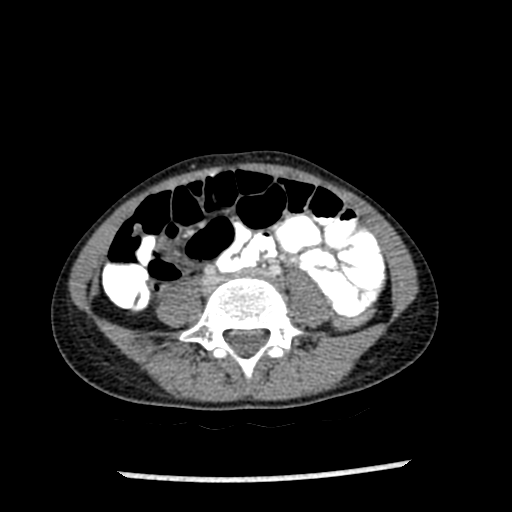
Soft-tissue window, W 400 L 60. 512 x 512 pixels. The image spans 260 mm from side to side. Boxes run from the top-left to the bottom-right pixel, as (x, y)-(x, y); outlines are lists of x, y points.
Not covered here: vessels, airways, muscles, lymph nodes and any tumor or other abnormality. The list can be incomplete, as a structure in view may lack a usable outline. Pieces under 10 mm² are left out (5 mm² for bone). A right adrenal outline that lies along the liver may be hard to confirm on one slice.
CT, axial slice, 7 y, girl, IV and oral contrast given.
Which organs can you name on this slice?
Small intestine and large intestine.
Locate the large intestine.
Outline (373, 308) (375, 308) (376, 311) (372, 318) (367, 322) (346, 331) (335, 332) (332, 330) (331, 321) (333, 318) (345, 317) (351, 319).
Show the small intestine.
Outline (233, 166) (315, 182) (330, 188) (353, 206) (373, 232) (384, 259) (385, 279) (375, 301) (353, 317) (340, 315) (307, 274) (273, 257) (232, 273) (222, 273) (209, 263) (198, 275) (168, 285) (160, 299) (143, 310) (130, 311) (116, 305) (104, 289) (102, 270) (106, 247) (122, 219) (149, 192).
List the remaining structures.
Bones: outline (237, 278) (258, 279) (270, 284) (281, 296) (290, 324) (300, 332) (291, 338) (289, 348) (281, 349) (283, 353) (280, 356) (271, 356) (268, 351) (273, 347) (267, 347) (256, 361) (249, 377) (228, 351) (224, 356) (217, 357) (212, 349) (208, 350) (197, 341) (180, 339) (183, 332) (198, 323) (215, 290) with a hole (263, 327) (270, 330) (268, 342) (249, 359) (237, 357) (222, 337) (222, 332) (227, 328)
Skin surface: outline (255, 151) (284, 152) (321, 167) (373, 199) (407, 232) (427, 263) (437, 293) (437, 322) (424, 351) (409, 366) (371, 387) (287, 409) (198, 411) (150, 406) (112, 397) (85, 382) (62, 357) (51, 326) (51, 302) (56, 281) (77, 242) (112, 205) (165, 168) (197, 156)